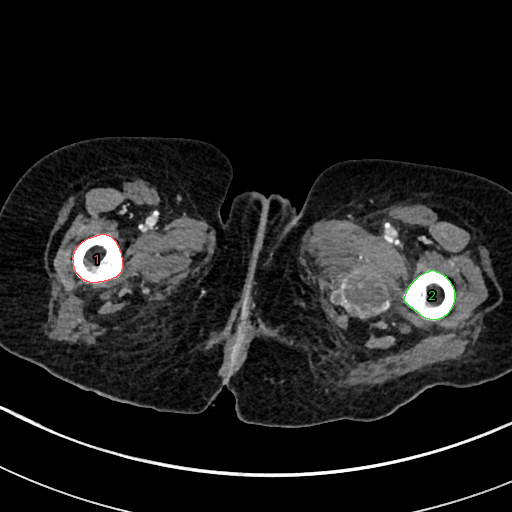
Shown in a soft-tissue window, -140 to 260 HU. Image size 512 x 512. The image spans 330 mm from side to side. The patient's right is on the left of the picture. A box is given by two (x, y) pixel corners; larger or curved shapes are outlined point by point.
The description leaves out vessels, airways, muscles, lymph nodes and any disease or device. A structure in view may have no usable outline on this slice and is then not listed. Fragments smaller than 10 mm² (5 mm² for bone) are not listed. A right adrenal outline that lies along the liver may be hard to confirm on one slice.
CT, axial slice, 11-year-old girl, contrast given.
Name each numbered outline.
1: right proximal femur
2: left proximal femur
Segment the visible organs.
Right proximal femur: (72, 234)-(122, 282)
Left proximal femur: (404, 270)-(454, 319)
Outer skin contour: outline (108, 136) (186, 138) (205, 142) (228, 160) (234, 192) (275, 195) (295, 204) (306, 196) (316, 179) (329, 167) (348, 160) (368, 158) (451, 168) (509, 188) (510, 376) (472, 387) (432, 387) (387, 417) (373, 422) (334, 421) (311, 427) (278, 428) (243, 422) (236, 416) (232, 402) (226, 396) (209, 408) (192, 414) (125, 405) (66, 383) (1, 349) (1, 202) (24, 173) (47, 154) (75, 142)